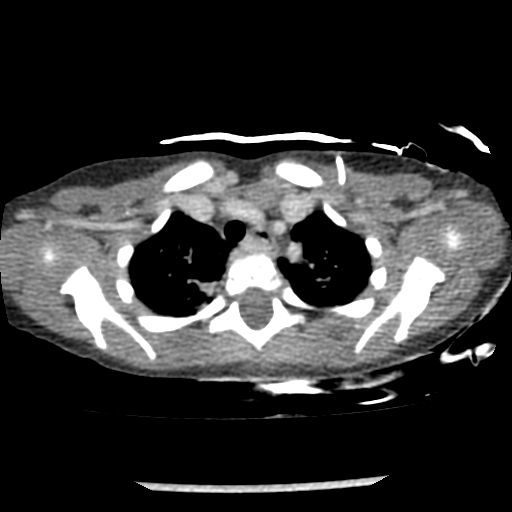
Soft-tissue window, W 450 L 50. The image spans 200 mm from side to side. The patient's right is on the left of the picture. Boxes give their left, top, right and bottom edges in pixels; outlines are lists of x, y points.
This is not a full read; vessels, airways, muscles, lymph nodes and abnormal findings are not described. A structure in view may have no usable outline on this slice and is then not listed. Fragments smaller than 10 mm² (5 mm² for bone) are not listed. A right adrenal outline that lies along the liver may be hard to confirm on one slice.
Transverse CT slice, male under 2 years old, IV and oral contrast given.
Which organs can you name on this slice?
Spinal canal, right lung, left lung and esophagus.
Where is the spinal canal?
At left=240, top=287, right=272, bottom=330.
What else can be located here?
Right lung: outline (177, 212) (210, 227) (223, 240) (226, 237) (224, 229) (229, 222) (240, 222) (244, 229) (242, 237) (228, 249) (223, 267) (215, 278) (187, 280) (205, 298) (185, 314) (165, 313) (147, 304) (138, 296) (130, 274) (136, 249) (158, 234)
Left lung: outline (315, 212) (322, 213) (337, 227) (358, 237) (369, 258) (370, 270) (364, 286) (344, 303) (317, 303) (303, 299) (296, 293) (281, 268) (284, 261) (289, 264) (305, 261) (303, 243) (294, 238) (293, 230)
Esophagus: left=250, top=228, right=275, bottom=249
Skeleton: left=44, top=249, right=53, bottom=261; outline (82, 266) (85, 266) (97, 281) (106, 301) (144, 339) (145, 345) (155, 353) (153, 359) (149, 357) (128, 332) (108, 319) (103, 319) (100, 325) (106, 346) (101, 348) (96, 344) (92, 333) (78, 318) (73, 296) (60, 291) (67, 279); left=116, top=278, right=133, bottom=303; left=117, top=243, right=133, bottom=267; outline (218, 296) (221, 296) (225, 303) (218, 311) (205, 319) (194, 320) (173, 330) (163, 332) (152, 332) (142, 326) (138, 319) (142, 315) (172, 318) (187, 318) (190, 316) (194, 316) (210, 304); left=151, top=208, right=170, bottom=232; outline (200, 161) (207, 163) (213, 170) (213, 174) (208, 179) (191, 187) (181, 189) (178, 191) (164, 190) (164, 186) (166, 183) (175, 174) (184, 168); outline (275, 297) (291, 315) (302, 316) (303, 320) (282, 328) (265, 342) (260, 349) (232, 329) (214, 332) (209, 330) (210, 322) (225, 312) (233, 302) (237, 302) (240, 317) (244, 323) (252, 330) (260, 330) (269, 323) (273, 315) (272, 300); left=226, top=239, right=282, bottom=295; left=276, top=162, right=321, bottom=187; left=282, top=287, right=308, bottom=307; left=333, top=298, right=373, bottom=318; outline (417, 256) (436, 266) (444, 274) (444, 279) (432, 286) (426, 306) (413, 319) (403, 339) (397, 342) (394, 339) (401, 321) (400, 314) (396, 313) (383, 323) (379, 327) (380, 330) (375, 331) (362, 348) (356, 352) (356, 345) (366, 328) (382, 314) (399, 292) (404, 281) (403, 276); left=366, top=236, right=382, bottom=257; left=370, top=267, right=386, bottom=289; left=446, top=231, right=459, bottom=248
Outer skin contour: outline (287, 150) (398, 154) (462, 172) (484, 184) (493, 193) (507, 222) (511, 244) (510, 273) (496, 302) (478, 321) (432, 351) (355, 381) (304, 378) (199, 381) (136, 375) (70, 353) (10, 322) (0, 270) (0, 241) (4, 213) (12, 199) (73, 170) (107, 160) (191, 151) (219, 152) (249, 159)